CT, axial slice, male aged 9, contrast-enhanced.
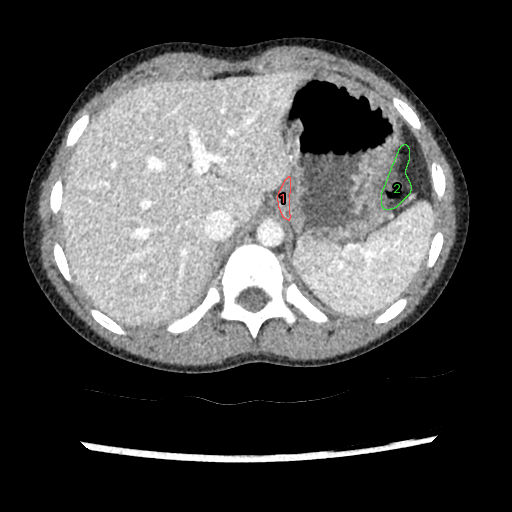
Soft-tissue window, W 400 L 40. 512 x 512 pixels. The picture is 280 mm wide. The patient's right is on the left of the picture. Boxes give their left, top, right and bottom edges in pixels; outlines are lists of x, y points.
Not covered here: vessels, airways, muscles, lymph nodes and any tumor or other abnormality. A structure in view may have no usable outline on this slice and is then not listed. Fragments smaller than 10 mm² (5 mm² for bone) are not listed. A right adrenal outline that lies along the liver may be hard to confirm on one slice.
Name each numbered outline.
1: pancreas
2: large intestine
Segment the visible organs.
The liver is at outline (286, 71) (312, 73) (296, 83) (282, 113) (284, 174) (272, 191) (263, 194) (256, 215) (219, 245) (209, 281) (202, 293) (183, 313) (157, 327) (132, 328) (108, 316) (78, 283) (64, 242) (63, 199) (68, 167) (90, 122) (113, 100) (147, 84). The spinal canal is at left=238, top=285, right=268, bottom=311. Pancreas at left=277, top=176, right=290, bottom=220. The stomach is at outline (313, 75) (336, 78) (365, 90) (385, 104) (400, 122) (399, 143) (379, 188) (380, 221) (370, 232) (352, 240) (302, 237) (297, 233) (292, 218) (293, 172) (287, 170) (284, 117) (299, 83). Spleen: outline (419, 199) (430, 203) (434, 223) (421, 266) (401, 295) (375, 313) (349, 317) (331, 309) (308, 288) (293, 263) (299, 238) (358, 242). Large intestine: left=381, top=144, right=411, bottom=209. Bones: left=50, top=181, right=62, bottom=212; left=54, top=244, right=70, bottom=279; outline (84, 115) (88, 117) (87, 125) (77, 141) (72, 145) (68, 145) (67, 138) (69, 131) (72, 126); outline (92, 310) (97, 310) (114, 321) (121, 328) (123, 333) (115, 333) (104, 327) (94, 318) (92, 315); outline (212, 287) (214, 287) (217, 290) (219, 299) (207, 309) (198, 321) (185, 331) (177, 333) (169, 331) (168, 327) (170, 325) (191, 313) (203, 302) (209, 290); outline (244, 245) (263, 247) (275, 256) (282, 268) (281, 296) (294, 318) (292, 322) (288, 322) (283, 316) (269, 317) (261, 323) (254, 337) (245, 322) (226, 319) (221, 315) (225, 301) (222, 284) (225, 267) (236, 249) with a hole (248, 285) (263, 288) (272, 298) (263, 309) (255, 313) (234, 303) (238, 292); outline (292, 284) (294, 284) (300, 293) (326, 317) (325, 321) (317, 322) (311, 320) (299, 308) (286, 299) (286, 290); outline (400, 299) (404, 299) (406, 303) (403, 309) (397, 315) (386, 322) (377, 323) (375, 321) (392, 304); outline (394, 98) (401, 100) (411, 108) (417, 116) (420, 123) (420, 126) (418, 128) (413, 127) (397, 110) (394, 105); left=428, top=232, right=443, bottom=266; left=431, top=163, right=445, bottom=196. The skin surface is at outline (278, 38) (330, 40) (365, 52) (400, 78) (436, 120) (461, 168) (469, 206) (465, 241) (447, 284) (430, 308) (400, 334) (365, 353) (327, 365) (298, 367) (248, 363) (219, 371) (181, 373) (133, 363) (96, 347) (78, 334) (52, 306) (32, 273) (24, 248) (23, 219) (28, 188) (63, 118) (98, 74) (143, 48) (170, 42) (241, 46).